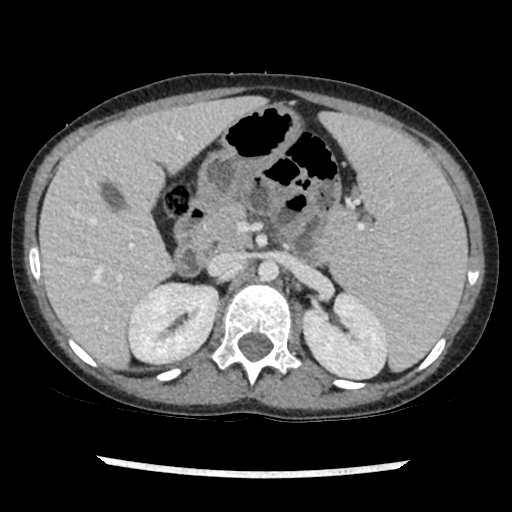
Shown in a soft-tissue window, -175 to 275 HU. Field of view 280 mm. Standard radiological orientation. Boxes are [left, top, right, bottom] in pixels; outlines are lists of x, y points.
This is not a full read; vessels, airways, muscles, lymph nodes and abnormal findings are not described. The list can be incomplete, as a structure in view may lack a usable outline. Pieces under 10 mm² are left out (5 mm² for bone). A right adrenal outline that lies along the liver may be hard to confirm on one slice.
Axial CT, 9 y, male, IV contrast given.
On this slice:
The liver is at outline 245,96 260,96 265,101 231,121 163,182 151,207 151,221 175,269 144,292 132,306 125,328 126,365 113,367 99,361 68,331 54,310 44,284 39,245 40,219 54,176 78,145 109,126 179,106 with a hole 98,178 109,179 120,187 128,200 126,208 115,213 107,206 95,186. Gallbladder: outline 98,180 109,182 117,187 125,199 125,205 123,208 118,211 115,211 111,208 98,189. The right kidney is at outline 171,281 207,285 217,290 218,302 213,324 203,344 187,357 163,365 146,363 136,358 130,349 130,315 144,295. Large intestine at [161, 181, 192, 218]. The duodenum is at outline 194,196 201,205 211,210 211,212 199,221 192,234 193,241 205,255 205,264 197,274 192,277 186,277 178,272 174,262 174,253 178,244 178,241 174,236 174,226 176,222 190,210 191,200. Pancreas: [194, 201, 253, 252]; outline 339,204 342,204 349,210 358,214 356,224 359,231 356,233 343,235 339,238 332,246 326,264 320,265 316,261 317,247 330,216. Stomach at outline 269,104 292,108 301,119 300,131 277,155 249,173 227,203 216,209 204,205 196,196 198,174 206,157 224,148 220,135 247,112. Small intestine: outline 307,131 317,133 326,141 337,159 341,175 341,196 319,234 314,252 315,265 273,247 267,226 253,218 246,205 236,198 250,174 270,163. The spinal canal is at [238, 333, 273, 361]. Left kidney: outline 341,292 366,306 378,318 385,332 385,362 377,374 367,379 347,379 334,375 316,359 304,338 302,316 307,309 322,310 334,324 340,324 334,312 334,303. The spleen is at outline 323,112 369,118 409,138 439,168 461,210 466,233 467,266 458,307 433,346 401,371 393,371 390,367 387,331 381,318 346,290 330,270 330,257 335,245 346,236 371,231 374,218 362,203 360,174 320,119. Bones at [29, 248, 40, 278]; outline 70,340 78,345 94,361 95,365 87,363 79,357 72,349 69,342; [157, 369, 180, 380]; outline 252,285 268,286 285,300 290,320 286,347 300,363 297,367 287,367 284,372 272,365 265,365 252,383 240,361 234,361 222,368 212,357 225,336 225,317 229,306 238,293 with a hole 252,329 265,333 274,344 273,349 256,362 247,360 237,346 238,339; [334, 380, 363, 389]; outline 441,339 444,340 444,345 438,356 425,367 419,368 435,345; [468, 271, 478, 283]. Skin surface: outline 212,72 315,76 375,90 429,119 450,139 472,168 489,203 497,234 499,263 495,297 485,328 472,351 452,372 419,397 380,415 330,421 279,421 242,414 205,418 159,415 109,399 89,387 52,355 32,329 16,290 11,236 18,188 34,156 62,128 109,98 159,80.